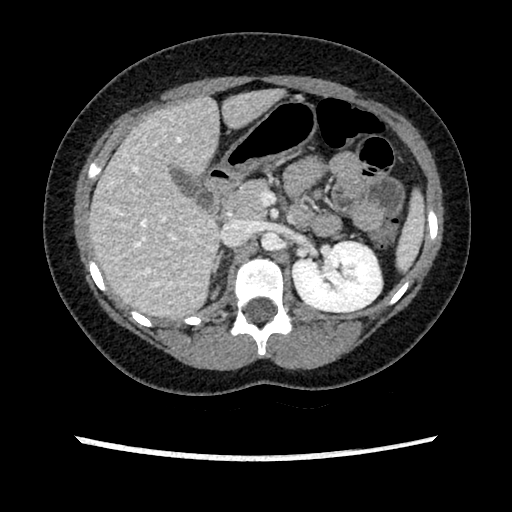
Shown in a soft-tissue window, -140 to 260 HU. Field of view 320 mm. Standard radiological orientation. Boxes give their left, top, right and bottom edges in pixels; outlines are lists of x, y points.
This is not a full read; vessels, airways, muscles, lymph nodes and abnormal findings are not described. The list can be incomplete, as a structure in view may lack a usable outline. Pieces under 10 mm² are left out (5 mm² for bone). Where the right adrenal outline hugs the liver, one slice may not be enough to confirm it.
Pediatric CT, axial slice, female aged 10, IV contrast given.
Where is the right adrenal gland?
At left=210, top=279, right=225, bottom=300; outline (222, 248) (224, 249) (224, 251) (218, 261) (218, 267) (214, 273) (213, 269) (218, 254).
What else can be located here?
Spinal canal: left=242, top=296, right=277, bottom=323
Liver: outline (203, 96) (214, 98) (219, 111) (216, 150) (207, 166) (197, 175) (175, 165) (169, 167) (168, 173) (175, 187) (205, 211) (218, 230) (207, 295) (203, 304) (192, 313) (173, 318) (153, 317) (127, 304) (104, 277) (90, 240) (90, 203) (107, 164) (140, 121) (164, 106); outline (280, 88) (285, 90) (285, 93) (248, 124) (237, 129) (232, 129) (224, 122) (222, 117) (222, 105) (229, 97) (241, 93)
Gallbladder: outline (172, 167) (177, 168) (193, 176) (207, 185) (213, 191) (216, 201) (216, 209) (213, 215) (184, 194) (176, 186) (170, 173)
Spleen: outline (414, 186) (417, 187) (423, 194) (424, 230) (421, 244) (413, 263) (407, 271) (401, 273) (396, 265) (395, 251) (408, 215) (411, 193)
Stomach: outline (289, 100) (306, 102) (312, 107) (316, 127) (311, 138) (301, 146) (260, 165) (247, 175) (240, 176) (227, 168) (222, 163) (222, 158) (229, 148) (274, 107)
Pancreas: left=229, top=179, right=267, bottom=221
Duodenum: outline (219, 164) (221, 164) (230, 172) (242, 179) (242, 182) (232, 192) (227, 201) (229, 217) (222, 222) (218, 222) (214, 218) (217, 212) (216, 194) (206, 181) (206, 176) (208, 172)
Small intestine: outline (372, 136) (386, 138) (393, 146) (395, 161) (389, 175) (399, 180) (405, 189) (403, 210) (392, 216) (385, 215) (381, 225) (373, 231) (360, 229) (347, 217) (341, 218) (342, 229) (331, 236) (318, 236) (309, 229) (298, 227) (284, 210) (287, 199) (282, 180) (284, 169) (304, 156) (330, 158) (343, 150) (355, 149) (363, 138)
Large intestine: outline (324, 96) (339, 98) (371, 111) (385, 123) (387, 131) (359, 137) (342, 149) (326, 147) (320, 137) (315, 112) (316, 101); outline (396, 216) (400, 216) (397, 233) (390, 248) (386, 251) (382, 251) (372, 243) (368, 236) (368, 233) (378, 231) (383, 226) (386, 218) (392, 218)
Left kidney: outline (342, 240) (360, 242) (374, 252) (384, 286) (374, 300) (360, 309) (343, 313) (323, 311) (307, 304) (297, 293) (292, 278) (292, 265) (299, 258) (310, 258) (320, 266) (329, 251)
Bones: left=89, top=164, right=100, bottom=177; left=90, top=262, right=104, bottom=289; left=132, top=311, right=151, bottom=326; left=185, top=316, right=200, bottom=324; outline (256, 259) (267, 260) (278, 267) (282, 278) (282, 305) (291, 327) (285, 334) (271, 333) (266, 340) (263, 354) (258, 353) (258, 345) (251, 335) (247, 333) (234, 335) (231, 332) (238, 314) (239, 300) (235, 291) (238, 271) (244, 264) with a hole (258, 295) (269, 297) (278, 307) (278, 312) (273, 320) (261, 330) (249, 324) (241, 313) (242, 306) (250, 298); left=390, top=283, right=407, bottom=303; left=428, top=212, right=437, bottom=238
Skin surface: outline (230, 32) (309, 36) (337, 42) (371, 56) (398, 75) (432, 108) (449, 131) (461, 157) (471, 210) (469, 251) (461, 279) (439, 316) (417, 342) (393, 363) (359, 381) (319, 390) (255, 385) (218, 395) (181, 395) (155, 389) (124, 373) (99, 350) (66, 307) (52, 278) (44, 247) (44, 199) (54, 156) (74, 120) (114, 77) (139, 60) (182, 42)